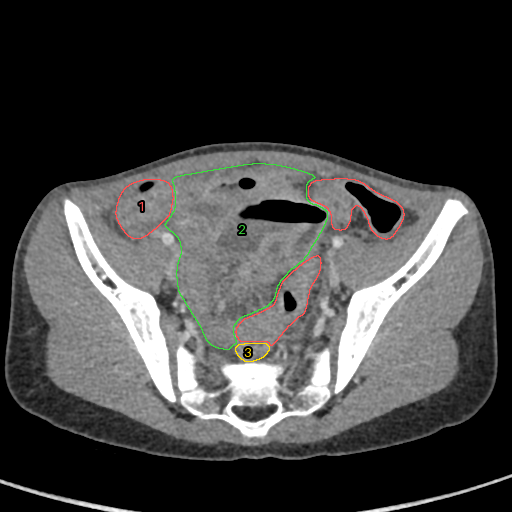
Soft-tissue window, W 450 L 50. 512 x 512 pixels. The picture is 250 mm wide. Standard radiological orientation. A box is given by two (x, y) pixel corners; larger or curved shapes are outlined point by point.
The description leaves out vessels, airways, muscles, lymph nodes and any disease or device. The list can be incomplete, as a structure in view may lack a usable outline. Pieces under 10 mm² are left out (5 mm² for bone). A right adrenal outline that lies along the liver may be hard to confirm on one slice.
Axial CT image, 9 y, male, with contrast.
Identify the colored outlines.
1: large bowel
2: small bowel
3: rectum
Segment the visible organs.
[{"structure": "small bowel", "location": ["outline (252, 163) (276, 164) (312, 174) (315, 177) (306, 185) (306, 197) (327, 211) (327, 219) (308, 254) (280, 281) (273, 300) (241, 317) (233, 327) (236, 343) (229, 349) (223, 349) (206, 340) (178, 291) (176, 270) (181, 253) (180, 242) (164, 224) (175, 206) (174, 177)"]},
{"structure": "large bowel", "location": ["outline (143, 179) (160, 179) (168, 182) (172, 189) (173, 199) (169, 215) (155, 229) (141, 238) (132, 238) (124, 232) (118, 223) (115, 214) (116, 205) (121, 192) (126, 186)", "outline (316, 255) (320, 257) (320, 270) (309, 290) (304, 313) (289, 325) (272, 345) (266, 341) (240, 341) (235, 332) (238, 324) (244, 318) (271, 306) (276, 299) (282, 281) (299, 265)", "outline (334, 178) (358, 180) (376, 192) (396, 201) (402, 207) (404, 215) (393, 236) (387, 239) (377, 236) (371, 230) (364, 212) (357, 205) (351, 210) (347, 227) (341, 230) (334, 229) (328, 209) (308, 196) (308, 186) (311, 182)"]},
{"structure": "rectum", "location": ["outline (244, 343) (266, 343) (269, 346) (269, 350) (263, 357) (259, 359) (253, 361) (244, 361) (237, 355) (235, 351) (235, 347) (238, 344)"]},
{"structure": "bone", "location": ["outline (67, 201) (79, 209) (97, 248) (116, 274) (154, 299) (167, 349) (171, 386) (175, 396) (173, 400) (160, 392) (120, 315) (84, 271) (66, 221) (64, 206)", "outline (179, 348) (193, 358) (193, 377) (197, 388) (203, 392) (224, 390) (230, 385) (231, 381) (223, 370) (228, 365) (266, 364) (280, 369) (276, 381) (285, 392) (300, 393) (312, 382) (318, 356) (326, 351) (329, 354) (329, 395) (310, 413) (286, 416) (265, 434) (248, 436) (223, 419) (196, 415) (181, 401) (177, 361) with a hole (267, 403) (274, 403) (278, 409) (258, 422) (245, 422) (231, 411) (234, 405)", "outline (449, 200) (460, 202) (466, 212) (453, 226) (443, 249) (430, 268) (388, 310) (357, 368) (347, 383) (336, 391) (338, 347) (352, 296) (358, 290) (385, 280) (402, 267) (418, 249)"]},
{"structure": "body surface (skin)", "location": ["outline (229, 142) (276, 142) (313, 148) (405, 179) (454, 188) (474, 203) (485, 225) (493, 256) (497, 372) (491, 393) (473, 415) (426, 437) (361, 453) (294, 460) (205, 461) (152, 455) (93, 441) (51, 425) (15, 400) (4, 381) (0, 365) (8, 328) (12, 269) (22, 232) (41, 200) (63, 184) (108, 176) (191, 148)"]}]